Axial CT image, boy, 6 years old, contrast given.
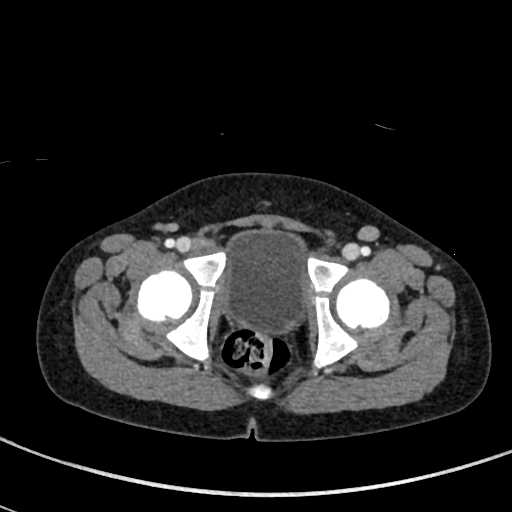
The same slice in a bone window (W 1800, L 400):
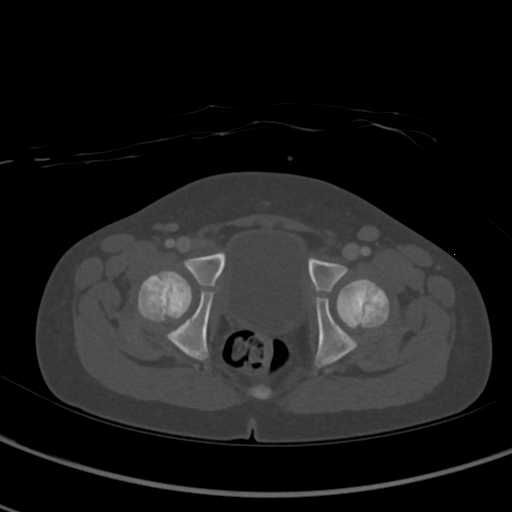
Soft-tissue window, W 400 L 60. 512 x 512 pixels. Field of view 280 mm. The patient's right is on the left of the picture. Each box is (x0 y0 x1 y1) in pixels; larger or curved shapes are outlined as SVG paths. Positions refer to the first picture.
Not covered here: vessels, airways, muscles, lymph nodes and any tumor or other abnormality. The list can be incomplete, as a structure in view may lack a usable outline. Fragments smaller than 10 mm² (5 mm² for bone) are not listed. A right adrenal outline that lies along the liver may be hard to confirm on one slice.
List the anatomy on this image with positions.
- Urinary bladder: outline M250 230L291 233L302 243L305 303L298 322L287 331H259L241 323L226 309L228 243L237 233Z
- Rectum: outline M240 326L283 338L289 344L291 350V360L288 365L278 374L263 380L229 369L221 361L218 354L219 349L225 336L231 330Z
- Right femoral head: (138 271 191 320)
- Left femoral head: (336 279 389 328)
- Other bones: outline M202 290L213 292V297L206 328L207 356L204 359H198L182 351L167 337V335L193 315L200 302V293Z; (184 252 225 286); (253 388 269 397); (308 258 347 291); outline M316 297H325L328 299L329 312L333 320L356 342V346L352 350L335 361L319 367L315 363L318 349Z
- Skin surface: outline M235 172L284 173L327 182L375 206L455 259L476 285L489 324L490 368L478 396L451 415L418 425L357 437L291 443L201 439L162 433L99 417L56 396L40 369L36 326L44 290L60 259L90 234L187 184Z